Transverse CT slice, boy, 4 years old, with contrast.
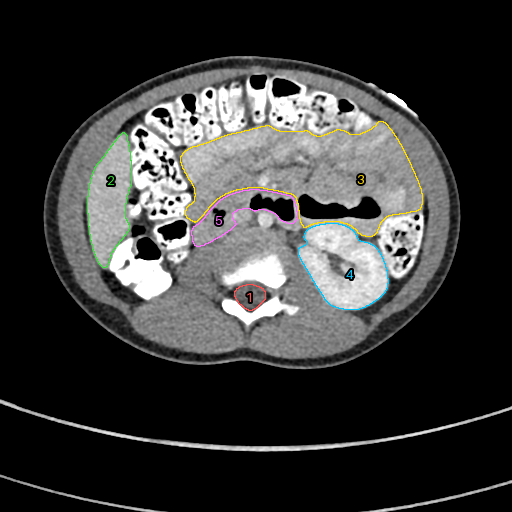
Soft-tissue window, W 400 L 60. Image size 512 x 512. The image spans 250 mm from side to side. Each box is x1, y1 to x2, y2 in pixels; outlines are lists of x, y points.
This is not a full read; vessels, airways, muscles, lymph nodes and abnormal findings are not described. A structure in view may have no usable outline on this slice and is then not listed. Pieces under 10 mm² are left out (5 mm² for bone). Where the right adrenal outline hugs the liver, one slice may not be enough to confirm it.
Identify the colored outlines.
1: spinal canal
2: liver
3: small intestine
4: left kidney
5: duodenum
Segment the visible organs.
| Label | Position |
|---|---|
| Spinal canal | x1=234 y1=284 x2=265 y2=310 |
| Liver | outline [122, 132, 127, 135, 131, 160, 131, 185, 125, 204, 125, 217, 129, 229, 111, 253, 107, 266, 102, 267, 95, 257, 90, 240, 88, 189, 94, 167] |
| Duodenum | outline [249, 189, 267, 190, 290, 195, 296, 206, 296, 220, 293, 223, 287, 223, 280, 220, 274, 213, 264, 209, 255, 211, 249, 208, 238, 209, 232, 214, 236, 224, 230, 230, 204, 245, 194, 245, 191, 235, 193, 226, 223, 197] |
| Small intestine | outline [378, 121, 385, 122, 401, 144, 421, 188, 422, 204, 416, 211, 387, 216, 372, 236, 361, 235, 350, 225, 339, 221, 303, 227, 298, 204, 292, 194, 262, 187, 226, 193, 195, 222, 185, 215, 186, 207, 194, 200, 195, 194, 182, 168, 180, 156, 192, 146, 265, 125, 280, 131, 307, 130, 320, 136, 336, 129, 359, 134] |
| Large intestine | outline [256, 72, 281, 76, 345, 96, 359, 105, 373, 123, 356, 132, 335, 127, 321, 133, 308, 128, 286, 129, 261, 123, 185, 147, 177, 160, 186, 180, 185, 190, 192, 198, 183, 209, 183, 216, 190, 225, 191, 245, 171, 274, 170, 286, 142, 300, 109, 269, 115, 250, 132, 226, 126, 214, 134, 181, 130, 133, 144, 121, 146, 111, 162, 101]; x1=378 y1=212 x2=423 y2=278 |
| Left kidney | outline [325, 223, 349, 227, 359, 240, 374, 245, 380, 252, 387, 270, 387, 288, 369, 305, 359, 309, 330, 305, 302, 263, 298, 248, 306, 243, 303, 237, 305, 231] |
| Bones | outline [274, 297, 277, 297, 282, 304, 297, 307, 297, 310, 294, 313, 290, 314, 283, 308, 272, 316, 262, 316, 246, 324, 237, 316, 225, 311, 222, 307, 222, 302, 225, 299, 230, 299, 238, 303, 247, 312, 251, 313, 262, 304]; outline [270, 255, 275, 255, 277, 257, 282, 269, 282, 273, 285, 276, 285, 280, 277, 288, 270, 287, 255, 279, 244, 279, 231, 284, 228, 284, 224, 281, 223, 277, 225, 275, 234, 273, 239, 268, 252, 260, 261, 260] |
| Skin surface | outline [225, 56, 310, 62, 378, 86, 402, 100, 418, 116, 451, 166, 459, 198, 459, 233, 453, 259, 441, 285, 402, 328, 354, 359, 330, 367, 291, 369, 249, 361, 184, 364, 155, 357, 119, 339, 91, 318, 72, 298, 54, 269, 44, 234, 44, 198, 53, 166, 72, 134, 93, 113, 134, 86, 175, 68] |